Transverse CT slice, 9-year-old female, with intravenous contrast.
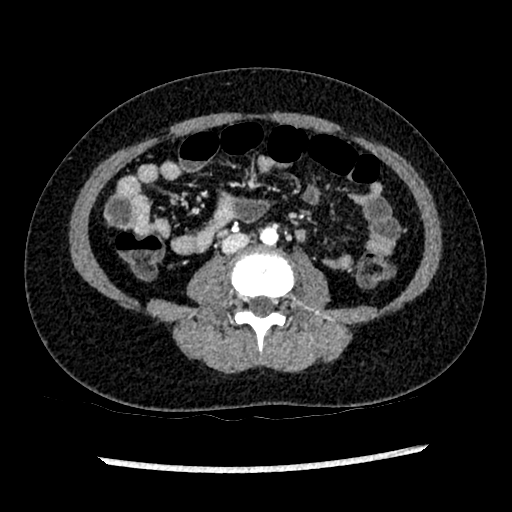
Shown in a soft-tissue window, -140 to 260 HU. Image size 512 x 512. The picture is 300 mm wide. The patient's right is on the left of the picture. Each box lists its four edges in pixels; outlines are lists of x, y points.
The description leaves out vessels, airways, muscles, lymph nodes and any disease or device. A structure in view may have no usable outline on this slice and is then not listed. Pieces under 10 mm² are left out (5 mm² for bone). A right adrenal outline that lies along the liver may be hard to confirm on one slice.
Structures:
Small intestine: outline (241, 121) (257, 121) (264, 130) (263, 140) (247, 153) (235, 156) (219, 151) (195, 171) (184, 171) (172, 180) (159, 175) (151, 183) (141, 183) (141, 191) (150, 202) (149, 221) (151, 223) (164, 216) (169, 222) (167, 239) (158, 233) (139, 236) (130, 229) (106, 223) (104, 205) (114, 193) (120, 177) (134, 175) (142, 163) (158, 166) (165, 160) (177, 163) (178, 147) (188, 135) (200, 130) (218, 132) (224, 126); outline (217, 190) (226, 191) (241, 198) (268, 200) (271, 204) (258, 219) (251, 223) (244, 223) (237, 218) (231, 219) (216, 230) (211, 244) (206, 250) (200, 253) (185, 255) (175, 253) (170, 246) (173, 237) (194, 233) (210, 222) (217, 203); outline (279, 123) (300, 126) (308, 134) (333, 134) (379, 158) (382, 193) (401, 229) (391, 254) (382, 255) (365, 246) (369, 238) (368, 223) (361, 213) (361, 207) (349, 195) (367, 194) (367, 185) (334, 173) (309, 157) (294, 165) (278, 167) (268, 174) (258, 171) (257, 157) (266, 154) (268, 133); left=294, top=228, right=305, bottom=243; left=303, top=185, right=319, bottom=204; left=323, top=254, right=354, bottom=270; about 52.6 cm² on this slice
Large intestine: left=115, top=231, right=164, bottom=280; left=356, top=252, right=397, bottom=289; about 9.5 cm² on this slice
Skeleton: left=231, top=253, right=293, bottom=298; outline (239, 311) (250, 311) (255, 316) (261, 318) (264, 318) (271, 313) (278, 313) (285, 317) (285, 321) (281, 326) (277, 324) (272, 324) (267, 329) (263, 337) (263, 344) (260, 351) (258, 347) (256, 332) (254, 329) (248, 323) (236, 323) (234, 318)
Outer skin contour: outline (250, 67) (312, 72) (371, 94) (400, 114) (423, 136) (467, 197) (477, 220) (485, 255) (483, 306) (465, 348) (439, 376) (423, 387) (360, 408) (261, 406) (181, 413) (148, 411) (115, 403) (92, 392) (69, 375) (42, 342) (26, 298) (24, 256) (32, 215) (61, 161) (105, 115) (146, 90) (195, 74)